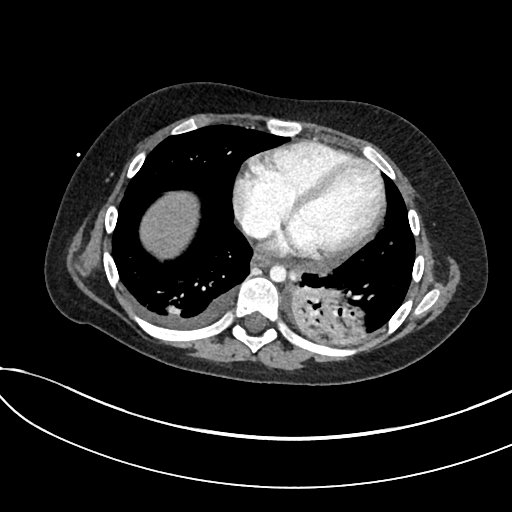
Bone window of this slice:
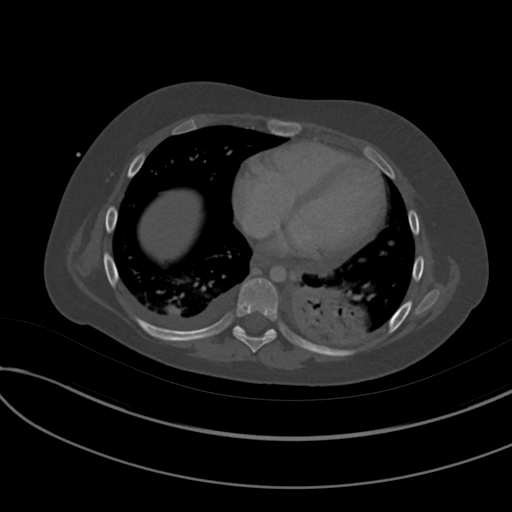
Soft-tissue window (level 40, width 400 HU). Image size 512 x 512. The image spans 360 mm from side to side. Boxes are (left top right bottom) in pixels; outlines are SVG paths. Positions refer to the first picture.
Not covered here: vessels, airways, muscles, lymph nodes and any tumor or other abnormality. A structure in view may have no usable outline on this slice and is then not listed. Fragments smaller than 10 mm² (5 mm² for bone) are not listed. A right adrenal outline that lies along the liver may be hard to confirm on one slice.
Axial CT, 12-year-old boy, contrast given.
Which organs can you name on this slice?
Right lung, liver, heart, vertebral canal, esophagus and left lung.
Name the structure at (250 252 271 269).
Esophagus.
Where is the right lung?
Outline M218 125L257 130L285 139L279 145L247 157L233 180V225L251 249L249 272L242 281L214 297L194 315L185 316L183 308L172 302L176 300L179 304V299L184 296L182 292L167 301L163 312H158L149 308L147 303H141L120 278L112 253L118 209L128 184L147 156L163 140Z with a hole M176 188L193 189L200 195L203 219L188 250L176 260L162 265L141 248L137 225L143 211L161 191Z.
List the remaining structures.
Liver: outline M171 190H184L195 194L200 204V216L188 246L175 257L162 260L150 253L142 244L140 224L151 205L161 195Z
Heart: outline M295 140L322 143L352 152L373 164L383 181L385 214L381 226L363 246L325 273L276 263L268 254L251 245L234 214L233 190L243 162Z
Vertebral canal: (245 312 266 332)
Left lung: outline M386 178L395 184L405 203L415 243V257L409 287L401 304L382 326L369 331L364 312L351 303L357 297L350 291L312 287L302 283V276L307 273L326 276L375 236L386 212Z
Bone: outline M105 253H107L110 256L117 271L118 278L114 286L108 280L104 268L103 258Z; (105 206 117 232); outline M140 154H143V161L137 171L132 176L129 177L127 173L130 164Z; outline M228 313L230 314L231 319L229 323L220 331L206 337L186 341L165 340L156 337L147 332L136 320V318H139L159 328L188 331L211 326L218 322Z; (172 120 195 133); outline M237 325L244 330L247 336L250 337L260 338L269 329H273L275 331V337L260 346L255 351H252L248 345L234 335L233 329Z; (236 278 277 319); (268 120 300 135); outline M280 324H282L296 336L313 344L325 346L331 349L354 351L348 355L342 356H331L310 351L288 339L280 329Z; outline M367 147L373 149L389 165L394 174L393 178L379 168L364 153V149Z; outline M408 301H411V307L409 312L402 322L393 331L389 332L390 319L397 310Z; (408 210 419 234); (412 256 424 281); outline M435 290L438 291V294L434 302L426 309L419 313H416V309L425 296Z
Body surface (skin): outline M188 82L228 84L296 100L363 102L393 112L419 129L455 174L475 213L485 243V289L462 323L431 352L392 373L338 385H294L241 381L180 369L144 355L102 331L64 315L48 292L44 262L60 203L82 156L103 130L130 105L162 88Z